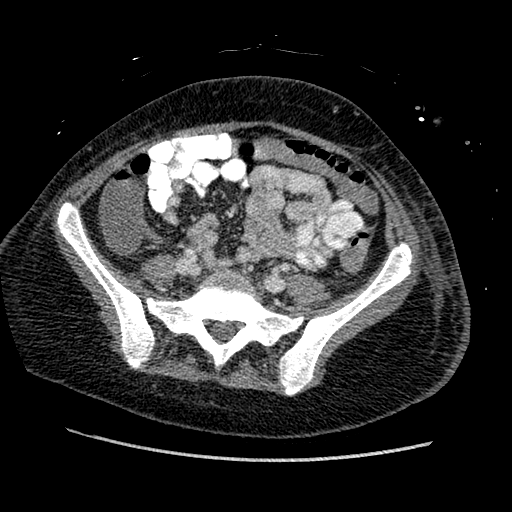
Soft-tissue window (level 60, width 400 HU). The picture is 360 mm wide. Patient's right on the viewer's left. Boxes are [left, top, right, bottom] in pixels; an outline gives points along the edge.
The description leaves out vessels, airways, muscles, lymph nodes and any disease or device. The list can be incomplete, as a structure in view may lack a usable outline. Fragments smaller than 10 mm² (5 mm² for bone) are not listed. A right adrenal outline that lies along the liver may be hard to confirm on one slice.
Transverse CT slice, 12-year-old girl, with intravenous and oral contrast.
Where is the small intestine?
Outline 210,134 228,134 252,140 256,153 246,164 271,164 320,176 335,200 353,207 362,220 362,227 330,258 326,267 318,270 302,269 289,259 278,256 220,269 206,268 187,239 188,230 200,218 213,213 217,217 211,226 216,233 215,249 220,253 234,252 243,230 246,189 235,180 216,177 204,195 187,193 180,199 180,220 174,225 152,208 147,175 152,164 150,149 156,144 183,136.
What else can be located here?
- Large intestine: outline 142,151 148,153 150,162 144,177 144,217 149,229 159,237 159,243 147,245 132,255 124,256 109,249 102,239 98,225 99,199 109,177; outline 278,135 299,138 343,156 357,165 374,184 379,196 378,217 361,271 357,275 349,275 343,270 341,256 348,243 364,229 366,224 362,214 351,202 339,197 335,186 326,176 277,161 257,158 258,138
- Skeleton: outline 65,203 69,203 76,209 84,235 100,263 141,302 145,320 153,335 153,344 147,355 142,356 146,359 141,361 137,367 129,363 127,354 124,352 120,322 110,296 60,231 57,220 60,209; outline 205,287 243,292 252,295 270,312 291,319 303,319 295,329 283,333 270,345 250,340 217,365 214,357 194,335 171,330 150,311 146,301 148,298 154,301 182,301 with a hole 204,316 239,319 245,327 229,345 220,345 201,326 200,320; outline 402,243 409,248 412,256 408,265 409,273 339,327 321,349 310,380 296,392 286,393 286,387 282,383 280,363 286,352 301,338 308,322 316,317 333,313 353,301 377,277 390,253
- Outer skin contour: outline 234,76 301,80 343,96 366,113 387,135 431,192 453,242 469,302 470,321 469,339 461,361 448,381 427,399 380,421 341,433 305,439 246,439 157,423 45,381 27,368 1,294 1,237 27,211 62,166 106,128 173,90 194,82